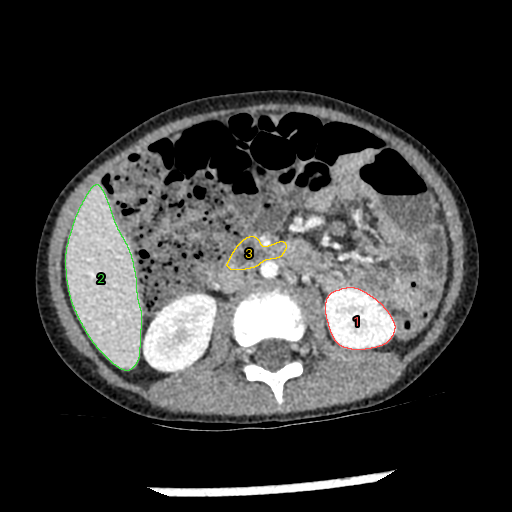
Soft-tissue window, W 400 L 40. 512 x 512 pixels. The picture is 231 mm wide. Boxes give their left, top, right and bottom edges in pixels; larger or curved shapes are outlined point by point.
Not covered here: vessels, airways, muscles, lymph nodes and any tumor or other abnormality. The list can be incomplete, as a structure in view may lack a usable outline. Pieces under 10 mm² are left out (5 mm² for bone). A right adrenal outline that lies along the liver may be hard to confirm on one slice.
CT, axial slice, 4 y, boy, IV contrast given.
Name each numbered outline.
1: left kidney
2: liver
3: duodenum
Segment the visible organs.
- Liver: outline (95, 184) (105, 194) (135, 271) (141, 310) (140, 347) (138, 360) (129, 370) (113, 364) (92, 342) (74, 310) (68, 291) (65, 269) (68, 238) (78, 209); 19.2 cm²
- Large intestine: outline (210, 118) (223, 122) (226, 130) (209, 156) (207, 166) (226, 189) (243, 221) (245, 233) (231, 250) (212, 287) (177, 297) (146, 319) (130, 244) (98, 180) (140, 148) (180, 128); outline (329, 120) (349, 122) (365, 127) (376, 134) (385, 145) (376, 149) (368, 148) (356, 153) (343, 154) (333, 165) (328, 166) (321, 160) (315, 159) (313, 156) (322, 129); left=395, top=305, right=433, bottom=339; 41.0 cm²
- Right kidney: outline (196, 294) (207, 294) (216, 303) (205, 350) (193, 363) (179, 371) (161, 372) (154, 369) (146, 361) (143, 352) (144, 336) (149, 325) (168, 304); 8.6 cm²
- Small intestine: outline (238, 111) (304, 111) (322, 118) (311, 157) (328, 167) (334, 167) (343, 156) (368, 150) (393, 147) (405, 154) (433, 190) (438, 220) (445, 235) (447, 269) (436, 309) (420, 303) (409, 312) (392, 313) (377, 297) (356, 285) (325, 292) (310, 275) (294, 270) (281, 260) (288, 249) (288, 240) (297, 238) (318, 252) (331, 254) (340, 263) (385, 264) (389, 260) (388, 248) (378, 235) (374, 217) (367, 208) (357, 207) (341, 214) (294, 210) (273, 231) (249, 231) (228, 188) (209, 166) (212, 154) (227, 133) (226, 117); 52.1 cm²
- Duodenum: left=226, top=236, right=286, bottom=269; 2.6 cm²
- Spinal canal: left=252, top=339, right=293, bottom=371
- Left kidney: outline (346, 287) (354, 287) (366, 292) (388, 311) (395, 328) (393, 335) (386, 343) (371, 348) (351, 349) (339, 345) (334, 340) (326, 319) (325, 302) (331, 292); 6.9 cm²
- Bones: outline (276, 290) (279, 294) (288, 296) (299, 309) (301, 317) (297, 322) (303, 326) (301, 336) (295, 341) (282, 337) (265, 337) (249, 346) (241, 345) (234, 334) (233, 320) (236, 309) (252, 294) (259, 294) (257, 297) (261, 298) (264, 294); outline (294, 362) (298, 362) (301, 365) (302, 372) (298, 376) (288, 378) (283, 383) (281, 397) (282, 401) (280, 403) (276, 399) (271, 387) (267, 383) (261, 380) (249, 380) (246, 377) (246, 373) (244, 370) (244, 368) (248, 365) (255, 365) (275, 373) (287, 364)
- Skin surface: outline (256, 91) (296, 91) (333, 98) (384, 120) (424, 146) (453, 179) (471, 217) (478, 255) (477, 285) (471, 306) (447, 346) (412, 383) (393, 397) (364, 409) (314, 419) (253, 425) (188, 423) (137, 414) (106, 398) (75, 374) (57, 353) (46, 333) (35, 287) (37, 252) (46, 219) (69, 181) (108, 146) (143, 122) (187, 102)